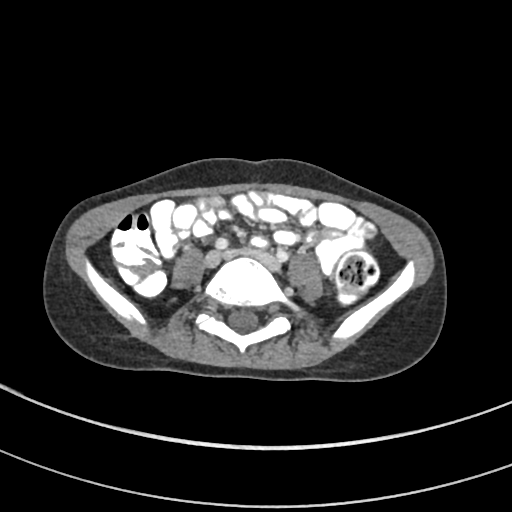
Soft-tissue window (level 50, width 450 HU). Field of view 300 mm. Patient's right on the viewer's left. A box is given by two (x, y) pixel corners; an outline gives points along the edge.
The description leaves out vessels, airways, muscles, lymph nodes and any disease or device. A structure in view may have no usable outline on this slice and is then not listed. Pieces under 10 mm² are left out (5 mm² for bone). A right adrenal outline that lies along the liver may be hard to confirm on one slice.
Pediatric CT, axial slice, female aged 9, contrast given.
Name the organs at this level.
Small intestine and large intestine.
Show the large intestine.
Outline (136, 211) (147, 211) (149, 214) (151, 234) (167, 272) (168, 279) (164, 289) (153, 298) (138, 294) (125, 283) (116, 269) (110, 250) (115, 226) (127, 213); (335, 250)-(380, 307).
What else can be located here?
Small intestine: outline (253, 189) (311, 200) (317, 204) (325, 201) (343, 204) (370, 220) (377, 228) (377, 234) (367, 248) (352, 248) (342, 253) (335, 263) (331, 280) (323, 272) (315, 251) (306, 244) (275, 244) (261, 249) (249, 243) (250, 236) (256, 232) (266, 235) (278, 229) (298, 234) (304, 232) (302, 227) (290, 222) (218, 221) (211, 235) (182, 244) (171, 260) (163, 258) (152, 226) (151, 206) (155, 202) (162, 199) (179, 202) (197, 196) (232, 196)
Bones: outline (87, 262) (109, 286) (133, 305) (140, 313) (144, 320) (144, 323) (141, 323) (133, 317) (128, 319) (119, 314) (98, 293) (88, 276) (86, 265); outline (200, 314) (206, 314) (215, 320) (222, 322) (241, 336) (264, 328) (277, 317) (284, 317) (289, 322) (290, 326) (283, 333) (279, 333) (261, 341) (251, 343) (247, 345) (243, 351) (241, 351) (231, 341) (228, 341) (218, 335) (201, 329) (196, 322); outline (244, 257) (259, 262) (271, 274) (291, 304) (279, 300) (262, 305) (230, 304) (206, 293) (208, 284) (226, 263); outline (410, 262) (413, 263) (414, 269) (413, 281) (403, 293) (380, 309) (361, 329) (352, 335) (345, 338) (334, 337) (334, 334) (346, 318) (382, 294) (399, 277)
Skin surface: outline (209, 158) (299, 160) (389, 198) (423, 218) (440, 244) (447, 285) (443, 324) (429, 351) (407, 369) (379, 379) (275, 381) (120, 369) (96, 363) (67, 345) (52, 326) (43, 299) (43, 274) (48, 251) (65, 216) (87, 198) (182, 164)